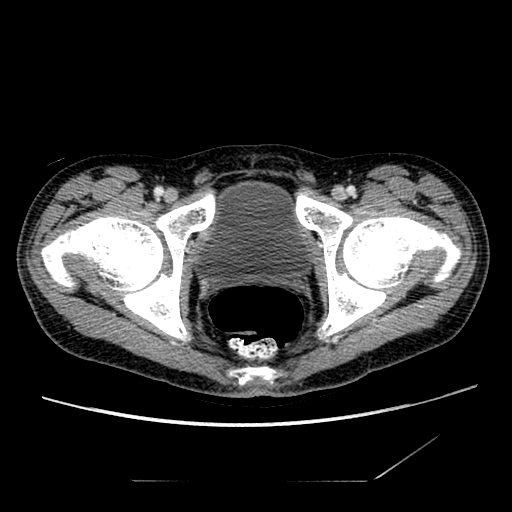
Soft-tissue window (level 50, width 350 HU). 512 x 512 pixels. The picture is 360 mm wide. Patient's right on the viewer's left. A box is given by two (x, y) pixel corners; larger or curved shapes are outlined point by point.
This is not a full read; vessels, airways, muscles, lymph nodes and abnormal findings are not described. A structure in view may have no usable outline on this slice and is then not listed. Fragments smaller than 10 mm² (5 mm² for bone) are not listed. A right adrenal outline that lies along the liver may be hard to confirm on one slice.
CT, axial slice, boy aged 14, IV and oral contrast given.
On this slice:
| Structure | Location |
|---|---|
| Right proximal femur | outline (99, 218) (133, 220) (154, 231) (161, 245) (162, 258) (158, 272) (148, 283) (132, 291) (111, 289) (103, 283) (92, 262) (82, 253) (74, 251) (61, 255) (63, 268) (71, 283) (61, 283) (51, 277) (42, 258) (43, 248) (63, 233) |
| Urinary bladder | outline (247, 181) (279, 187) (290, 196) (310, 256) (310, 265) (304, 275) (210, 281) (196, 272) (198, 247) (215, 221) (222, 192) |
| Rectum | outline (248, 282) (289, 288) (303, 298) (307, 310) (305, 326) (298, 341) (282, 355) (261, 363) (250, 363) (232, 354) (212, 329) (205, 312) (206, 303) (215, 291) |
| Left proximal femur | outline (386, 217) (410, 219) (448, 235) (461, 251) (451, 274) (439, 282) (433, 281) (447, 256) (447, 251) (442, 246) (434, 245) (429, 249) (416, 250) (402, 280) (394, 285) (375, 288) (358, 281) (344, 262) (346, 238) (360, 224) |
| Other bones | (91, 266)-(96, 272); outline (209, 194) (214, 199) (212, 220) (205, 229) (193, 231) (183, 249) (178, 297) (180, 318) (186, 333) (184, 338) (179, 338) (164, 332) (134, 313) (126, 306) (124, 298) (133, 291) (150, 286) (161, 274) (170, 277) (173, 272) (171, 253) (165, 236) (156, 225) (157, 220) (172, 210); outline (263, 367) (273, 370) (272, 376) (269, 379) (265, 379) (262, 375) (251, 374) (249, 376) (250, 378) (244, 383) (241, 384) (239, 382) (240, 378) (242, 378) (247, 373) (245, 371) (238, 371) (239, 370) (244, 368); outline (300, 195) (333, 206) (351, 217) (352, 222) (342, 231) (337, 245) (334, 261) (336, 271) (339, 275) (345, 273) (364, 288) (376, 289) (385, 294) (380, 305) (328, 335) (326, 334) (332, 326) (329, 324) (322, 329) (329, 312) (324, 243) (317, 231) (308, 229) (299, 221) (296, 202) |
| Outer skin contour | outline (234, 144) (282, 144) (334, 158) (401, 152) (423, 156) (452, 172) (474, 197) (489, 244) (489, 264) (483, 288) (458, 333) (431, 351) (348, 385) (284, 399) (225, 399) (201, 395) (74, 357) (58, 347) (38, 323) (20, 282) (16, 264) (18, 239) (26, 213) (46, 182) (64, 166) (91, 156) (139, 154) (178, 158) |